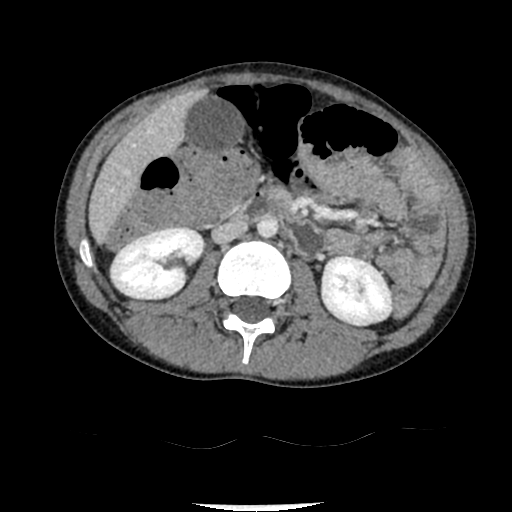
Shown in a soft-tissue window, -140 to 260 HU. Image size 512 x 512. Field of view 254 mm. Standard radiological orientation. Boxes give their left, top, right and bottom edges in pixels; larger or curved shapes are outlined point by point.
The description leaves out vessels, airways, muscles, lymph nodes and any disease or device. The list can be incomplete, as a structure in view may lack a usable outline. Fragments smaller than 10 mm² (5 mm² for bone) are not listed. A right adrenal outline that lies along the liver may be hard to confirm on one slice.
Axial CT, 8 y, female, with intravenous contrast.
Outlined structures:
[{"structure": "liver", "location": ["outline (201, 88) (207, 88) (207, 91) (194, 98) (183, 113) (180, 145) (171, 153) (157, 155) (143, 165) (133, 189) (98, 243) (90, 230) (88, 204) (106, 158) (116, 144) (154, 109) (179, 94)"]},
{"structure": "large intestine", "location": ["outline (276, 80) (304, 84) (313, 96) (312, 109) (298, 123) (300, 143) (293, 156) (271, 161) (260, 154) (262, 175) (259, 182) (229, 216) (215, 225) (205, 229) (186, 224) (163, 227) (135, 237) (114, 253) (103, 249) (103, 242) (149, 161) (158, 156) (168, 156) (186, 145) (202, 152) (223, 152) (242, 139) (246, 122) (233, 103) (215, 92) (216, 86)", "outline (390, 284) (395, 284) (399, 286) (414, 286) (421, 288) (423, 290) (423, 295) (418, 304) (413, 311) (402, 321) (397, 321) (390, 317) (394, 310) (394, 298)"]},
{"structure": "right kidney", "location": ["outline (179, 226) (196, 230) (203, 239) (202, 252) (192, 265) (188, 266) (183, 257) (174, 257) (163, 265) (164, 270) (179, 264) (184, 267) (183, 286) (173, 295) (156, 300) (139, 300) (119, 292) (109, 276) (109, 269) (117, 252) (142, 236)"]},
{"structure": "gallbladder", "location": ["outline (201, 96) (219, 97) (230, 103) (238, 111) (242, 120) (242, 132) (237, 142) (232, 146) (218, 151) (208, 151) (198, 149) (185, 140) (183, 124) (186, 112) (190, 105)"]},
{"structure": "spinal canal", "location": ["outline (244, 295) (260, 296) (267, 301) (269, 304) (269, 311) (264, 319) (258, 322) (251, 323) (244, 321) (234, 313) (232, 306) (235, 299)"]},
{"structure": "duodenum", "location": ["outline (265, 185) (271, 188) (273, 201) (278, 207) (287, 210) (293, 216) (311, 221) (325, 232) (326, 247) (322, 252) (314, 258) (302, 256) (294, 247) (283, 227) (270, 215) (263, 216) (253, 223) (249, 223) (243, 219) (232, 218) (256, 191)"]},
{"structure": "small intestine", "location": ["outline (334, 101) (356, 104) (388, 122) (397, 130) (402, 143) (415, 150) (431, 177) (445, 210) (446, 239) (439, 268) (426, 288) (396, 283) (363, 257) (349, 253) (329, 255) (327, 252) (329, 228) (361, 234) (379, 228) (394, 230) (401, 226) (398, 222) (385, 219) (374, 211) (361, 213) (353, 202) (325, 205) (307, 195) (293, 194) (270, 177) (271, 162) (292, 159) (298, 153) (301, 147) (300, 121)"]},
{"structure": "pancreas", "location": ["left=274, top=187, right=291, bottom=207"]},
{"structure": "left kidney", "location": ["outline (342, 255) (363, 259) (382, 275) (392, 299) (391, 312) (387, 318) (370, 325) (355, 326) (335, 317) (328, 310) (321, 297) (324, 267) (328, 260)"]},
{"structure": "bones", "location": ["left=80, top=240, right=91, bottom=265", "outline (252, 241) (264, 242) (275, 248) (288, 266) (289, 285) (276, 298) (246, 293) (235, 296) (228, 295) (219, 285) (219, 269) (226, 253) (241, 243)", "outline (230, 314) (233, 314) (242, 321) (250, 324) (255, 324) (265, 318) (269, 318) (271, 319) (274, 325) (274, 330) (271, 333) (260, 333) (255, 337) (249, 353) (247, 363) (244, 363) (242, 361) (244, 356) (244, 339) (242, 335) (237, 330) (227, 329) (223, 324) (224, 320)"]},
{"structure": "skin surface", "location": ["outline (242, 62) (277, 62) (312, 68) (365, 88) (430, 136) (459, 173) (475, 219) (475, 252) (469, 281) (445, 327) (422, 350) (396, 367) (364, 379) (322, 387) (283, 387) (243, 379) (180, 377) (146, 365) (109, 344) (88, 325) (70, 298) (56, 259) (54, 222) (64, 174) (82, 139) (110, 110) (144, 90) (201, 70)"]}]